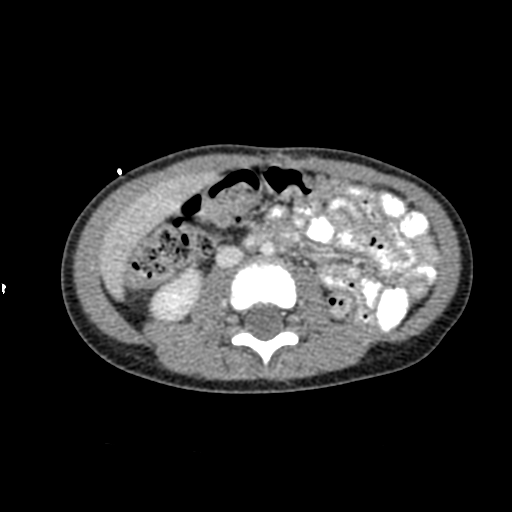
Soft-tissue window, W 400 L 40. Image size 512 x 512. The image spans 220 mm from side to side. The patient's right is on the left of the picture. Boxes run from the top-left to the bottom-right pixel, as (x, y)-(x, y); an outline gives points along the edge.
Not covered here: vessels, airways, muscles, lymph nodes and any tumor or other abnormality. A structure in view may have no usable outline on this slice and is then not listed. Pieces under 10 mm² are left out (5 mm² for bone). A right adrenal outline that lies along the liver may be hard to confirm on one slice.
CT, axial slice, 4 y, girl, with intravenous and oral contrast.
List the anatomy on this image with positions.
| Organ or tissue | Where |
|---|---|
| Liver | outline (197, 172) (217, 172) (219, 176) (166, 215) (137, 243) (123, 268) (120, 285) (122, 296) (120, 299) (116, 298) (105, 284) (100, 268) (100, 250) (108, 226) (128, 202) (151, 185) (171, 176); 9.0 cm² |
| Large intestine | outline (268, 165) (290, 166) (340, 181) (298, 198) (270, 201) (201, 263) (179, 271) (152, 289) (138, 291) (123, 286) (124, 272) (133, 252) (170, 214) (229, 171); (325, 291)-(352, 322); 20.3 cm² |
| Right kidney | (150, 270)-(200, 321); 3.3 cm² |
| Small intestine | outline (346, 183) (386, 190) (401, 198) (410, 212) (422, 211) (437, 243) (439, 270) (433, 286) (387, 331) (359, 328) (352, 319) (354, 294) (326, 287) (316, 272) (320, 263) (358, 265) (366, 263) (366, 257) (312, 239) (300, 242) (267, 239) (253, 251) (244, 246) (246, 229) (270, 206) (309, 198); 28.6 cm² |
| Bones | (231, 260)-(295, 309); outline (286, 331) (294, 333) (298, 338) (297, 342) (292, 345) (286, 344) (280, 346) (271, 354) (266, 362) (264, 362) (263, 358) (253, 348) (248, 345) (235, 345) (232, 343) (232, 338) (235, 335) (242, 332) (248, 333) (258, 340) (267, 341) (274, 338) (278, 334) |
| Skin surface | outline (214, 144) (346, 150) (401, 168) (434, 187) (461, 219) (472, 255) (469, 295) (461, 314) (446, 335) (427, 355) (403, 369) (340, 385) (279, 393) (216, 393) (173, 387) (124, 371) (98, 355) (76, 330) (62, 294) (62, 257) (76, 219) (100, 190) (124, 172) (180, 150) |